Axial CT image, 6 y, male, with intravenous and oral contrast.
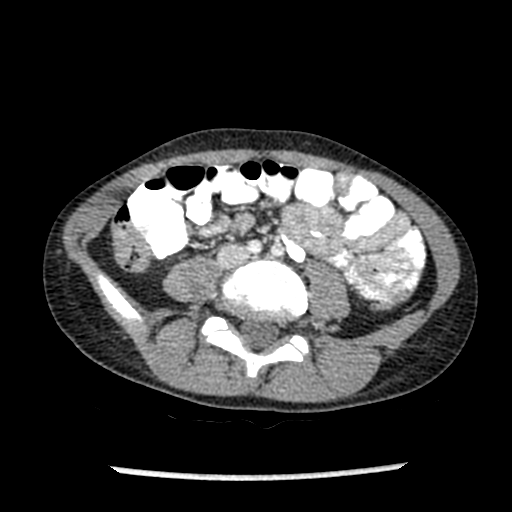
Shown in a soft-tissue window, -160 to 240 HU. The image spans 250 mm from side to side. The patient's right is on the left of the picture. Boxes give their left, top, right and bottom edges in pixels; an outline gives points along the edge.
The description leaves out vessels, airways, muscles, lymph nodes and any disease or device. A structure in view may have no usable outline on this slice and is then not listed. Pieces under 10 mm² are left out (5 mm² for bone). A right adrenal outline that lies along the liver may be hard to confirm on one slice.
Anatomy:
Small bowel: outline (246, 156) (270, 156) (342, 170) (369, 181) (412, 219) (421, 234) (425, 253) (415, 287) (390, 299) (368, 299) (335, 266) (310, 254) (302, 261) (296, 261) (279, 235) (264, 231) (187, 245) (159, 258) (150, 246) (143, 226) (129, 210) (128, 201) (133, 192) (146, 180) (171, 166)
Large bowel: outline (122, 204) (133, 219) (142, 227) (143, 236) (149, 250) (150, 261) (142, 270) (130, 271) (122, 268) (114, 253) (111, 238) (111, 223) (116, 210); left=370, top=294, right=409, bottom=313
Bone: outline (101, 277) (108, 280) (119, 292) (123, 298) (136, 311) (138, 318) (126, 316) (113, 307) (113, 305) (101, 287); outline (211, 317) (219, 317) (225, 321) (227, 328) (238, 338) (243, 350) (247, 354) (259, 356) (272, 354) (278, 348) (290, 343) (291, 338) (295, 335) (300, 336) (305, 340) (308, 350) (306, 353) (302, 354) (303, 359) (301, 361) (279, 360) (267, 363) (258, 368) (255, 376) (249, 376) (247, 374) (247, 360) (245, 358) (206, 340) (207, 336) (202, 332) (202, 328); outline (253, 262) (277, 262) (290, 268) (301, 280) (305, 291) (310, 294) (307, 296) (307, 307) (304, 312) (296, 315) (292, 313) (291, 308) (282, 305) (277, 310) (259, 308) (256, 310) (246, 301) (238, 302) (228, 297) (223, 291) (223, 285) (234, 277) (234, 272) (238, 268)
Body surface (skin): outline (213, 128) (295, 130) (323, 136) (396, 172) (446, 212) (461, 232) (472, 256) (477, 279) (477, 305) (469, 335) (444, 371) (412, 392) (349, 409) (307, 414) (240, 411) (199, 405) (130, 381) (100, 366) (71, 342) (50, 311) (43, 279) (46, 242) (59, 213) (82, 190) (140, 155) (174, 138)